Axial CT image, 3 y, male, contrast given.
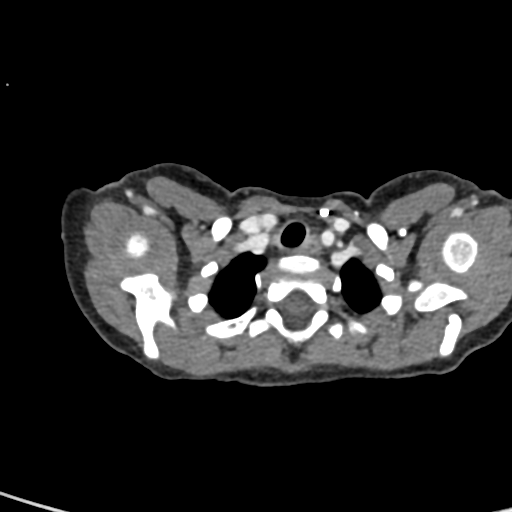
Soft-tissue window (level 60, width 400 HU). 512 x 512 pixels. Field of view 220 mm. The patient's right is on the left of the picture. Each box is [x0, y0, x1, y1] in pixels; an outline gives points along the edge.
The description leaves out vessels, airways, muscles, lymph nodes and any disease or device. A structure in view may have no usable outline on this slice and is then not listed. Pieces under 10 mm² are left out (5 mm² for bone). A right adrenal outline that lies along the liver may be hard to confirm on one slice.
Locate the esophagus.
At [292, 234, 321, 254].
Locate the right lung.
Outline 247,253 260,256 264,259 265,264 253,275 255,291 245,310 234,317 226,317 210,302 210,293 219,274 234,259.
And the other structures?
- Spinal canal: outline 293,293 300,293 306,295 314,304 314,309 311,316 308,320 303,323 292,323 286,317 282,309 282,303 284,300 290,294
- Left lung: outline 351,260 356,260 371,274 379,291 380,296 378,302 366,311 356,310 346,300 342,292 341,272 344,265
- Skeleton: outline 144,274 154,274 157,276 158,283 171,296 168,315 173,322 173,326 158,320 154,323 152,329 153,340 158,351 156,357 150,357 144,351 143,335 136,320 136,297 121,286 125,278; [128, 236, 146, 255]; [188, 293, 207, 312]; [201, 261, 217, 277]; outline 252,308 255,308 255,311 246,326 240,333 237,333 229,337 220,338 211,335 207,332 206,329 208,326 219,322 236,319; [211, 217, 231, 241]; outline 270,309 275,310 279,314 282,320 283,327 291,333 303,331 309,327 312,322 312,318 320,310 324,310 326,312 327,318 309,337 301,340 294,340 282,334 271,324 263,331 254,336 251,336 249,333 250,324 258,320 264,320 266,313; [256, 276, 259, 284]; outline 280,280 300,282 311,281 314,283 318,283 324,288 326,300 322,304 318,303 305,290 299,287 294,287 280,300 271,301 267,297 268,288 273,282 277,283; [279, 256, 318, 272]; [330, 324, 342, 338]; [334, 278, 339, 289]; [350, 322, 365, 332]; [367, 224, 387, 249]; [376, 264, 394, 281]; [382, 295, 401, 314]; [410, 282, 421, 289]; outline 435,283 446,284 457,288 461,290 466,296 463,299 456,299 450,301 433,310 421,311 417,309 415,306 416,299 427,287; [440, 314, 461, 355]; outline 455,233 467,234 473,239 477,245 473,262 463,272 458,272 452,269 445,261 442,252 444,244 447,239 452,234
- Outer skin contour: outline 157,164 184,165 228,186 258,187 298,196 366,191 398,176 423,170 454,174 510,195 510,329 456,367 420,377 347,379 262,387 160,376 109,345 87,320 68,283 61,239 62,209 73,192